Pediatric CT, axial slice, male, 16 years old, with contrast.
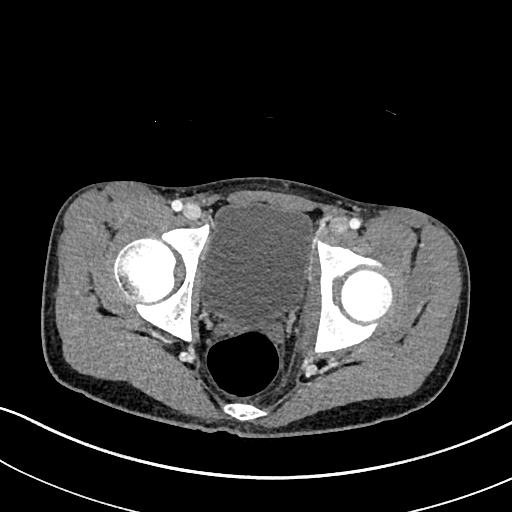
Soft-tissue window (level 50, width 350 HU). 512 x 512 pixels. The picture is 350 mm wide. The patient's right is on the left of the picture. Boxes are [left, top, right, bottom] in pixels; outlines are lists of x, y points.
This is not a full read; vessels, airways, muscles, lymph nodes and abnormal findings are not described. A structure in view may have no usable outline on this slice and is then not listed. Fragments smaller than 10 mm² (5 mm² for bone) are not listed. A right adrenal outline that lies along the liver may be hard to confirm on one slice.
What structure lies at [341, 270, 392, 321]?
Left femoral head.
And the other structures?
Urinary bladder: outline 240,203 264,203 302,212 312,223 309,265 297,303 283,315 260,324 238,325 213,315 202,305 199,293 200,271 214,216 222,206
Rectum: outline 251,329 265,331 276,342 281,364 279,376 272,387 256,396 231,399 220,393 211,382 206,371 205,352 213,341
Right femoral head: outline 141,238 150,238 161,242 170,250 175,259 172,289 162,298 152,302 140,302 129,298 119,287 114,275 114,265 118,253 130,242
Other bones: outline 205,225 208,226 209,230 197,259 191,288 189,316 191,338 186,340 145,319 136,306 141,303 165,300 172,296 184,282 186,266 182,256 162,238 163,234 179,228 199,228; [225, 404, 263, 419]; outline 319,242 347,249 376,263 374,265 358,264 332,280 331,297 340,313 354,324 364,326 372,322 375,327 368,337 358,343 329,351 316,350 322,309 320,287 322,269 318,252
Outer skin contour: outline 249,177 291,180 360,202 410,208 435,218 454,234 467,260 469,313 455,369 434,399 411,413 356,431 256,441 227,433 188,431 133,417 73,391 56,380 44,358 40,312 50,234 64,203 86,186 115,180 158,186 195,186